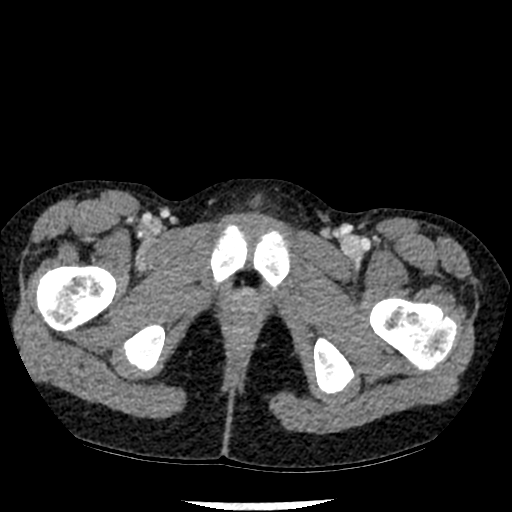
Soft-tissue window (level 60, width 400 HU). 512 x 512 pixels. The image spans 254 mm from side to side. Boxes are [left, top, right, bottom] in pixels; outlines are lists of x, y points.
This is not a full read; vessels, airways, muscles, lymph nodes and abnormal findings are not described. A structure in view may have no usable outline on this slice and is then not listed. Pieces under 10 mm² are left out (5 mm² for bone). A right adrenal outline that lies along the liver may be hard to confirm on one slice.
CT, axial slice, girl aged 8, with intravenous contrast.
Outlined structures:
Rectum: [229, 316, 255, 351]; area 1.9 cm². The upper right femur is at outline 60,267 99,267 110,273 115,281 113,297 106,307 82,323 65,330 54,329 49,325 36,298 36,287 41,278; area 9.7 cm². Upper left femur: outline 394,298 414,304 435,305 454,322 455,334 452,345 432,369 421,371 373,330 369,320 372,308 382,300; area 10.4 cm². Remaining bones: [124, 325, 164, 370]; [211, 225, 247, 281]; [253, 231, 289, 287]; [313, 338, 353, 393]. The body surface (skin) is at outline 241,178 291,182 343,210 399,208 437,214 469,230 493,255 510,280 510,299 497,338 469,395 431,439 412,449 371,461 281,469 227,460 161,459 107,449 78,437 51,408 22,359 1,300 1,226 37,195 69,182 132,182 171,198 182,198 219,182.